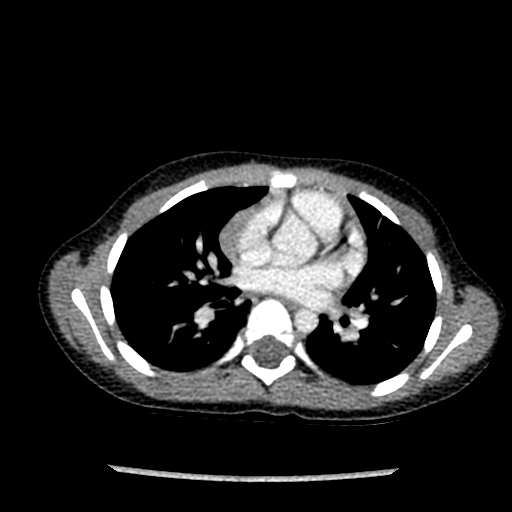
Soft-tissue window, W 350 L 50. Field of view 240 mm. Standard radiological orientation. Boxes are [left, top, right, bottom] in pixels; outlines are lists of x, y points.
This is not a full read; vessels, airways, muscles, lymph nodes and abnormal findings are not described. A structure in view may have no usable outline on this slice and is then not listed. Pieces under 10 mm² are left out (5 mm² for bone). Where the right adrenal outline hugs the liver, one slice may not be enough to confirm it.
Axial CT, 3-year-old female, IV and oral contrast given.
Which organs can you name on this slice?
Right lung, thymus, heart, vertebral canal, esophagus and left lung.
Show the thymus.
Outline 254,205 257,207 241,231 234,253 230,256 223,250 220,244 220,233 226,223 234,215 242,209; [340, 197, 356, 219].
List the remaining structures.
Right lung: outline 228,186 260,186 266,189 257,201 236,211 217,235 219,248 230,264 228,273 225,275 220,271 218,258 212,251 195,262 199,274 189,269 182,273 190,284 237,290 231,302 244,308 244,323 228,348 216,359 185,370 161,367 142,356 118,324 111,293 116,266 129,238 143,226 194,194 with a hole 199,235 204,244 201,256 194,245 with a hole 206,302 216,309 216,317 196,336 192,313
Heart: outline 304,188 320,190 334,197 365,243 361,268 344,291 321,309 309,307 288,295 244,289 237,282 233,268 244,231 260,206 276,194
Vertebral canal: [252, 336, 284, 365]
Esophagus: [284, 299, 301, 316]
Left lung: outline 351,197 372,206 380,219 391,221 411,238 425,258 435,294 433,317 420,350 398,372 370,382 349,380 328,371 311,357 306,346 308,337 322,318 331,323 333,333 342,344 353,346 358,344 361,331 370,324 372,317 366,306 345,299 368,262 369,251 368,237
Bone: outline 76,288 82,293 91,314 91,317 103,342 111,353 113,357 112,359 110,359 103,352 91,324 83,312 74,303 71,294; [100, 287, 113, 323]; [107, 234, 126, 271]; outline 121,342 130,347 145,361 148,369 151,372 150,375 138,371 125,359 118,347 118,345; outline 201,181 203,181 206,187 205,189 197,191 182,198 167,209 161,209 164,204 178,192; [225, 337, 243, 359]; outline 247,355 252,358 258,367 270,370 278,368 282,361 288,356 292,356 294,358 294,364 289,371 275,378 269,384 267,384 260,377 252,373 243,365 242,361 244,357; [246, 300, 292, 345]; [271, 175, 295, 187]; [295, 344, 309, 363]; outline 362,192 376,198 389,208 398,221 393,221 384,215 371,203 363,199 360,196; [373, 374, 407, 395]; outline 466,324 471,327 471,335 465,341 459,343 452,348 427,377 421,377 422,373 443,353 457,333; [425, 317, 441, 351]; [427, 254, 442, 291]
Body surface (skin): outline 212,151 353,160 386,170 419,190 442,217 465,260 494,291 501,304 502,319 497,338 479,374 459,392 438,403 403,415 367,421 318,421 261,414 222,415 156,409 122,401 91,382 64,354 46,325 38,297 44,266 65,241 95,220 139,178 173,160